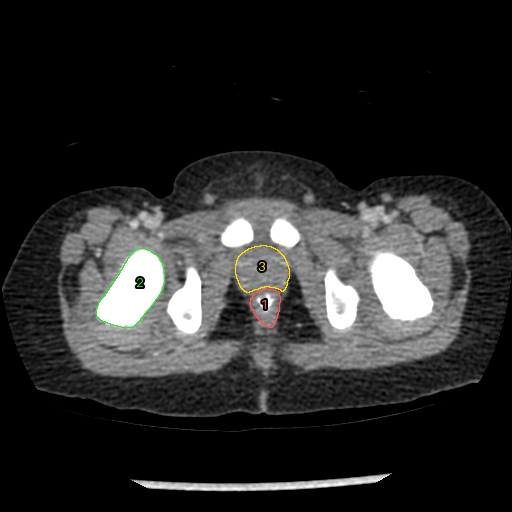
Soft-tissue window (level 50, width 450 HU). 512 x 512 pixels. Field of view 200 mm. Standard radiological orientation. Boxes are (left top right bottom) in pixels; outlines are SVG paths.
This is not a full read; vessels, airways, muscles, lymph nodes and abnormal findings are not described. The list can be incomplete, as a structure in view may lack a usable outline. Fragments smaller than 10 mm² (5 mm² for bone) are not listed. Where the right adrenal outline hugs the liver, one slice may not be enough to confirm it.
Transverse CT slice, boy under 2 years old, with intravenous and oral contrast.
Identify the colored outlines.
1: rectum
2: upper right femur
3: prostate gland
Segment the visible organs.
The upper right femur is at outline M137 248L150 250L160 258L164 269L163 288L150 308L133 327H121L102 321L96 316L98 302L129 255Z. Prostate gland: (235 245 289 292). The rectum is at (249 289 280 327). Upper left femur at outline M379 251L393 253L413 268L416 277L426 287L433 301V309L427 315L414 320H397L385 311L370 279V261Z. Remaining bones at (167 267 201 334); (221 218 253 246); (270 218 299 247); (324 270 359 330). The body surface (skin) is at outline M234 151H270L306 158L322 164L340 182L354 189L381 178L418 175L452 176L481 189L507 222L511 270L499 332L480 377L467 385L400 403L280 415L232 412L210 417L121 409L38 388L12 332L3 289L12 262L38 218L59 200L96 188L131 186L159 197L165 196L172 190L177 175L189 164Z.